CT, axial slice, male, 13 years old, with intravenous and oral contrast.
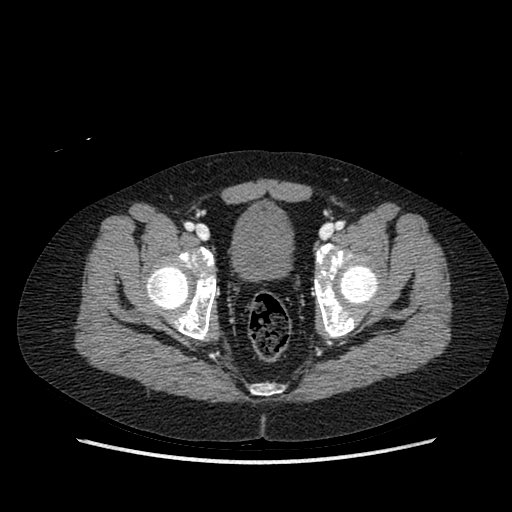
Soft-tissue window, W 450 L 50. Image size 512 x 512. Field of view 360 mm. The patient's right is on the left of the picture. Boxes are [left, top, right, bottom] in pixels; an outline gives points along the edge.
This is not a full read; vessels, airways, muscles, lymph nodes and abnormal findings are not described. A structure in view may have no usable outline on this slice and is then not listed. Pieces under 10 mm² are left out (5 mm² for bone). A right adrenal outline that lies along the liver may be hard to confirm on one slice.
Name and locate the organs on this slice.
Urinary bladder: outline 260,198 268,198 279,205 287,214 293,229 295,240 293,262 290,272 284,278 243,279 236,275 230,262 234,225 242,212. Rectum at [248, 292, 291, 361]. The right femoral head is at [147, 266, 187, 309]. Left femoral head at [341, 266, 377, 302]. Other bones: outline 209,277 213,277 215,280 215,294 209,314 207,331 205,335 199,339 187,335 178,329 179,318 189,309 196,293 198,281; [180, 253, 187, 260]; [200, 248, 213, 264]; [248, 382, 286, 395]; outline 316,281 323,291 329,287 333,292 335,299 341,307 338,319 340,321 345,321 349,318 353,320 353,327 346,333 334,336 326,330 316,295; [316, 244, 332, 262]; [330, 251, 343, 277]. Skin surface at outline 238,150 307,152 343,160 378,174 460,218 489,251 508,291 497,338 481,372 447,397 406,417 353,435 309,443 263,440 197,443 170,439 113,421 40,378 22,355 16,321 28,276 56,232 86,206 152,174 194,158.